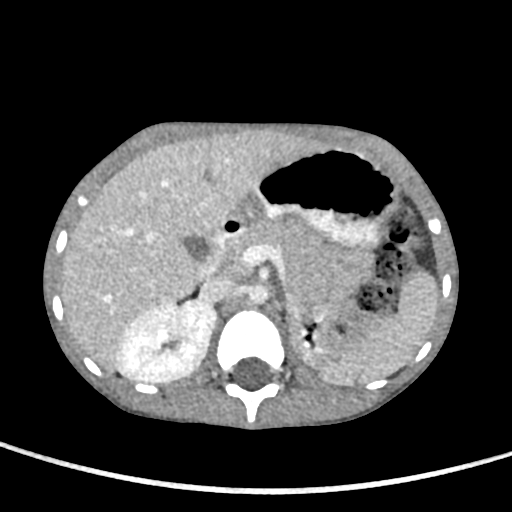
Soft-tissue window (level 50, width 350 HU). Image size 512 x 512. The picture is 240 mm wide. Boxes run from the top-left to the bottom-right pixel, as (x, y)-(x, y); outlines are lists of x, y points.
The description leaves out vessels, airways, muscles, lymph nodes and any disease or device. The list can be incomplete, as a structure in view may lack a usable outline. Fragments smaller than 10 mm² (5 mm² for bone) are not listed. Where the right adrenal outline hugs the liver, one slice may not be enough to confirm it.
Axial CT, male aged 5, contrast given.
Outlined structures:
The spinal canal is at (231, 357)-(273, 391). The liver is at outline (242, 129) (298, 134) (330, 145) (284, 161) (260, 177) (224, 216) (209, 239) (197, 233) (185, 233) (179, 244) (196, 264) (194, 287) (184, 297) (166, 301) (134, 317) (115, 344) (115, 369) (112, 372) (104, 369) (80, 347) (64, 312) (63, 260) (80, 217) (114, 174) (141, 152) (175, 139); 60.2 cm². The gallbladder is at (180, 234)-(213, 261); 1.4 cm². Spleen: outline (420, 266) (435, 278) (439, 301) (432, 327) (416, 355) (392, 373) (364, 384) (346, 386) (322, 380) (320, 376) (324, 372) (351, 355) (387, 318) (398, 313) (403, 284); (414, 236)-(425, 249); 13.0 cm². Stomach at outline (336, 146) (366, 152) (392, 174) (399, 186) (399, 203) (372, 245) (357, 246) (330, 239) (295, 213) (269, 218) (251, 190) (261, 178) (282, 164); 22.0 cm². Pancreas at outline (257, 218) (269, 220) (274, 219) (281, 222) (284, 226) (283, 239) (277, 245) (257, 241) (246, 246) (242, 250) (240, 256) (240, 262) (246, 269) (246, 273) (242, 279) (234, 278) (221, 270) (226, 259) (228, 240) (247, 232) (250, 229) (250, 221); 3.7 cm². Duodenum: outline (233, 209) (239, 210) (245, 216) (249, 226) (248, 229) (231, 236) (227, 240) (225, 257) (220, 267) (208, 278) (197, 284) (197, 263) (207, 263) (215, 256) (214, 248) (210, 240) (215, 236) (222, 226) (225, 217); 2.9 cm². Small intestine at outline (287, 214) (298, 216) (333, 242) (369, 247) (372, 252) (370, 278) (349, 294) (349, 300) (358, 313) (385, 318) (353, 351) (321, 371) (300, 361) (290, 336) (282, 253) (286, 227) (279, 219); 22.4 cm². Large intestine: outline (402, 200) (416, 215) (423, 231) (421, 237) (412, 245) (417, 267) (402, 282) (395, 314) (362, 313) (352, 304) (351, 295) (371, 279) (373, 248); 9.3 cm². Right kidney at outline (189, 300) (208, 304) (216, 312) (214, 328) (201, 364) (190, 374) (169, 382) (142, 382) (121, 374) (115, 364) (115, 351) (126, 327) (141, 314) (167, 302) (180, 306); 14.1 cm². Bones at (53, 296)-(63, 319); (56, 231)-(66, 252); (84, 358)-(100, 375); (136, 383)-(156, 393); outline (243, 311) (262, 314) (274, 325) (283, 349) (283, 358) (278, 368) (274, 368) (255, 355) (242, 357) (226, 370) (220, 365) (217, 352) (222, 332) (226, 324) (236, 314); outline (229, 384) (235, 384) (249, 392) (259, 390) (268, 384) (275, 384) (278, 386) (278, 388) (274, 396) (265, 397) (259, 403) (256, 409) (254, 419) (250, 422) (248, 420) (246, 407) (243, 401) (238, 397) (230, 395) (226, 391) (226, 386); (367, 380)-(386, 389); (416, 342)-(430, 361); (428, 219)-(440, 233); (442, 275)-(450, 296). The skin surface is at outline (169, 121) (304, 122) (344, 126) (386, 140) (407, 158) (431, 190) (445, 216) (455, 247) (459, 275) (457, 303) (447, 336) (430, 364) (410, 385) (375, 410) (349, 421) (248, 432) (133, 415) (110, 402) (76, 371) (56, 340) (44, 303) (43, 267) (52, 229) (73, 188) (97, 162) (136, 132).